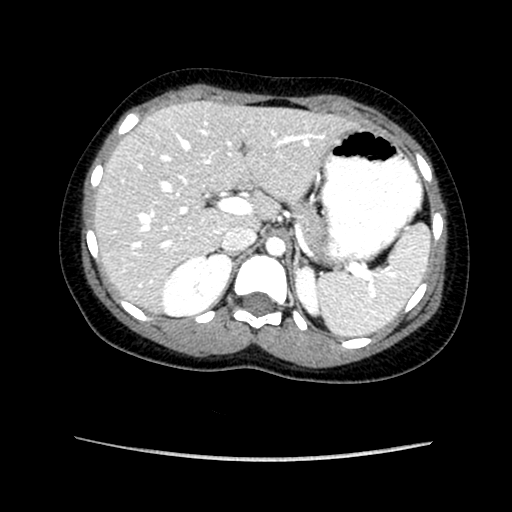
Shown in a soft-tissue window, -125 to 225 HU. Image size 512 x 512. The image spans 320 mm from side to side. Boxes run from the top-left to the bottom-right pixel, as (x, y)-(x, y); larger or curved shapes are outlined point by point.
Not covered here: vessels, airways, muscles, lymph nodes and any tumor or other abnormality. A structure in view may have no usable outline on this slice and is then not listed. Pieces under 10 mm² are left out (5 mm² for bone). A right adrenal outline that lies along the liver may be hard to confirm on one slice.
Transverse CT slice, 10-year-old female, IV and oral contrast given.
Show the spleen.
Outline (418, 223) (429, 230) (429, 254) (423, 275) (401, 310) (381, 328) (368, 334) (342, 336) (332, 332) (322, 316) (319, 277) (335, 271) (363, 277) (385, 268) (397, 241).
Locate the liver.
Outline (193, 101) (318, 112) (345, 118) (355, 125) (339, 134) (330, 144) (300, 198) (291, 203) (283, 201) (277, 215) (269, 220) (263, 219) (257, 230) (245, 225) (232, 225) (215, 249) (178, 262) (163, 280) (161, 312) (155, 313) (123, 295) (108, 274) (98, 245) (97, 198) (106, 167) (124, 138) (155, 112).
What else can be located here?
Right kidney: outline (212, 254) (223, 254) (231, 261) (229, 277) (219, 295) (208, 307) (192, 315) (178, 317) (166, 314) (162, 308) (162, 291) (170, 273) (181, 263) (191, 258) (196, 256) (208, 257)
Right adrenal gland: (217, 249)-(240, 256)
Spinal canal: (244, 293)-(272, 315)
Pancreas: (293, 201)-(324, 254)
Left adrenal gland: outline (295, 244) (298, 247) (299, 254) (306, 259) (308, 263) (306, 264) (299, 259) (294, 271) (295, 276) (293, 277) (293, 263) (296, 253)
Left kidney: (295, 266)-(319, 316)
Stomach: outline (354, 129) (366, 129) (382, 135) (406, 156) (420, 177) (422, 198) (413, 217) (386, 247) (369, 257) (338, 262) (328, 260) (322, 254) (325, 236) (321, 198) (323, 164) (332, 144)
Bones: (86, 231)-(98, 256); (91, 165)-(102, 186); (119, 114)-(138, 133); (121, 301)-(146, 320); (196, 311)-(214, 323); outline (238, 310) (246, 311) (256, 318) (264, 316) (266, 314) (279, 312) (281, 318) (280, 322) (277, 325) (264, 323) (261, 326) (256, 327) (251, 325) (247, 321) (237, 320) (234, 317) (234, 314); (235, 255)-(286, 303); (293, 311)-(306, 330); (342, 337)-(370, 348); (405, 284)-(426, 311); (417, 155)-(431, 180); (433, 213)-(442, 239)
Skin surface: outline (184, 68) (220, 68) (267, 76) (348, 78) (386, 92) (417, 117) (434, 140) (451, 173) (463, 207) (469, 242) (465, 304) (455, 331) (440, 351) (419, 367) (388, 379) (365, 383) (319, 383) (254, 369) (194, 371) (169, 367) (125, 353) (94, 332) (74, 301) (60, 265) (58, 231) (68, 182) (94, 135) (132, 92) (161, 74)